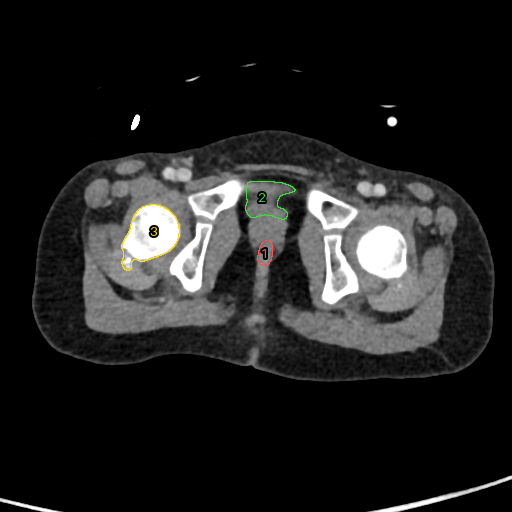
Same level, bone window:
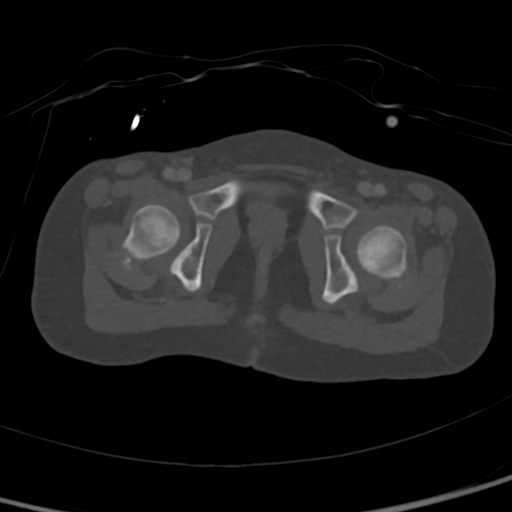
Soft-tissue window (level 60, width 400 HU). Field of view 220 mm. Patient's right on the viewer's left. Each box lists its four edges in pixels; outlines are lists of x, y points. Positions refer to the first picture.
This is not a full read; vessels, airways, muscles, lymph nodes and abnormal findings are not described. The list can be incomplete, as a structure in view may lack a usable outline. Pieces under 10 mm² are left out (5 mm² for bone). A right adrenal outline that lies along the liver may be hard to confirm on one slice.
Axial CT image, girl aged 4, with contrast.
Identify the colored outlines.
1: rectum
2: urinary bladder
3: right proximal femur
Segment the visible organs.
- Urinary bladder: left=245, top=181, right=295, bottom=219; about 2.6 cm² on this slice
- Rectum: left=257, top=240, right=272, bottom=265
- Uterus and cervix: left=249, top=216, right=286, bottom=243; about 1.5 cm² on this slice
- Right proximal femur: outline (150, 204) (163, 206) (175, 216) (179, 228) (177, 241) (169, 251) (161, 255) (144, 261) (134, 259) (131, 262) (131, 268) (126, 270) (121, 263) (123, 257) (121, 244) (130, 228) (136, 211) (142, 206); about 4.8 cm² on this slice
- Left proximal femur: left=358, top=226, right=406, bottom=279; about 4.0 cm² on this slice
- Other bones: outline (198, 223) (210, 224) (211, 230) (203, 258) (201, 285) (198, 289) (189, 291) (183, 286) (181, 281) (170, 272) (170, 266) (175, 257) (196, 236) (196, 225); outline (231, 180) (237, 181) (241, 186) (241, 190) (233, 205) (220, 210) (213, 219) (197, 215) (194, 212) (188, 199) (190, 196) (205, 192); left=308, top=190, right=357, bottom=229; left=322, top=235, right=358, bottom=303
- Outer skin contour: outline (260, 130) (301, 134) (368, 162) (428, 176) (452, 188) (471, 207) (487, 238) (495, 274) (491, 331) (483, 350) (474, 360) (451, 373) (431, 377) (304, 381) (196, 355) (167, 355) (123, 365) (94, 363) (63, 353) (48, 342) (36, 322) (32, 307) (34, 266) (42, 225) (64, 185) (77, 172) (100, 160) (140, 152) (184, 150)